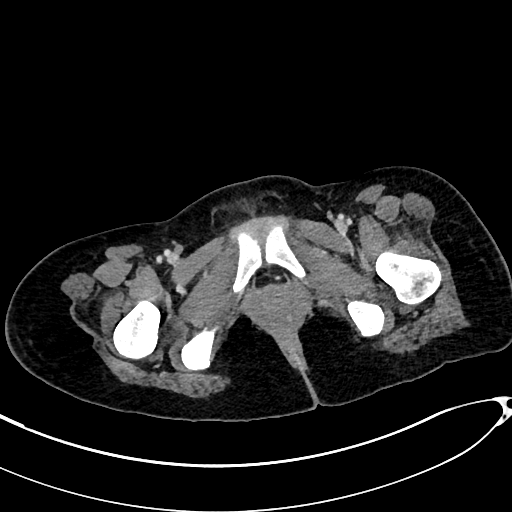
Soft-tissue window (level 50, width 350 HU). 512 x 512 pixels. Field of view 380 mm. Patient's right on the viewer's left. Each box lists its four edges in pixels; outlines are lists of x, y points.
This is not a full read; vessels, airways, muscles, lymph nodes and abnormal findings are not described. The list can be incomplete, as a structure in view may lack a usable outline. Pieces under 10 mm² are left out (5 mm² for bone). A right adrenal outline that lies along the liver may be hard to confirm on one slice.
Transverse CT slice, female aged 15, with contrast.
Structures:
[{"structure": "right proximal femur", "location": ["outline (142, 300) (149, 301) (159, 310) (160, 319) (157, 342) (153, 350) (143, 357) (135, 358) (125, 356) (116, 348) (113, 342) (113, 332) (117, 324)"]},
{"structure": "left proximal femur", "location": ["outline (383, 252) (393, 252) (431, 260) (440, 273) (440, 281) (437, 288) (420, 302) (406, 303) (401, 301) (397, 297) (396, 291) (376, 272) (375, 261)"]},
{"structure": "other bones", "location": ["outline (203, 331) (209, 331) (213, 333) (211, 351) (209, 355) (209, 364) (201, 369) (190, 369) (182, 361) (182, 349) (188, 342)", "outline (241, 234) (246, 234) (256, 242) (259, 248) (261, 262) (249, 277) (245, 285) (240, 290) (236, 291) (234, 290) (234, 283) (236, 279) (240, 257) (238, 237)", "outline (276, 227) (279, 227) (281, 229) (287, 246) (302, 267) (304, 271) (304, 274) (302, 276) (300, 277) (286, 267) (278, 263) (270, 262) (266, 259) (266, 241) (271, 231)", "outline (355, 301) (374, 304) (381, 309) (383, 313) (383, 324) (381, 329) (377, 333) (372, 335) (362, 334) (348, 310) (348, 305) (351, 302)"]},
{"structure": "skin surface", "location": ["outline (391, 166) (420, 168) (446, 180) (469, 203) (490, 233) (510, 267) (509, 346) (455, 361) (418, 379) (345, 405) (317, 407) (270, 419) (197, 422) (115, 411) (72, 397) (26, 370) (8, 346) (4, 322) (16, 288) (38, 262) (69, 242) (123, 226) (165, 220) (214, 190) (253, 178) (280, 175) (310, 184) (332, 184)"]}]